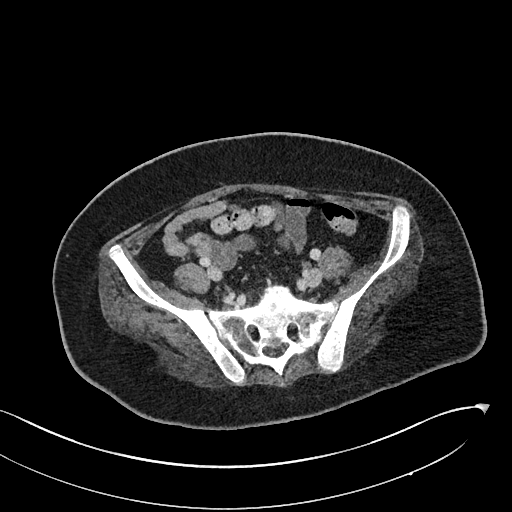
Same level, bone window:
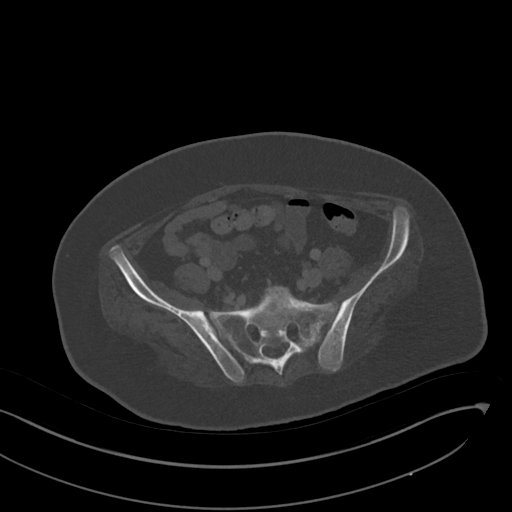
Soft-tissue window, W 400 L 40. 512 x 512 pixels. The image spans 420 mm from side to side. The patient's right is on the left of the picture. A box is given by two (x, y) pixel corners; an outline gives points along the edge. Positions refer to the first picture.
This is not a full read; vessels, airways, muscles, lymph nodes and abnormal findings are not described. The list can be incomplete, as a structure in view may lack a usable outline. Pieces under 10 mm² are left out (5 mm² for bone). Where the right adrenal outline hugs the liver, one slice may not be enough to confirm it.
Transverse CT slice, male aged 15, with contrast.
Structures:
Small intestine: outline (222, 199) (237, 205) (230, 211) (218, 213) (209, 219) (199, 220) (186, 226) (179, 233) (181, 238) (185, 239) (196, 232) (207, 232) (221, 240) (227, 240) (242, 232) (250, 232) (260, 237) (258, 245) (253, 250) (239, 253) (238, 260) (229, 269) (216, 267) (207, 256) (192, 252) (182, 256) (174, 256) (165, 251) (161, 238) (167, 223) (188, 209); (272, 198)-(313, 253); 33.8 cm²
Large intestine: (210, 205)-(276, 234); (320, 201)-(359, 236); 15.1 cm²
Bones: outline (116, 245) (119, 246) (139, 276) (154, 293) (178, 308) (186, 310) (200, 309) (203, 311) (218, 340) (243, 370) (243, 377) (239, 381) (234, 381) (225, 375) (194, 331) (181, 318) (162, 307) (147, 302) (131, 288) (110, 255) (110, 249); outline (275, 286) (286, 288) (298, 300) (314, 304) (331, 302) (334, 307) (337, 306) (330, 318) (319, 328) (319, 338) (303, 351) (292, 354) (280, 374) (269, 364) (246, 360) (227, 338) (219, 334) (210, 318) (210, 311) (252, 308) (263, 299) (268, 288) with a hole (289, 322) (299, 325) (302, 340) (300, 343) (295, 343) (286, 336) (285, 327) with a hole (250, 323) (255, 324) (260, 331) (261, 338) (258, 342) (251, 342) (246, 335) (246, 327) with a hole (276, 336) (286, 341) (289, 347) (278, 358) (267, 357) (261, 352) (265, 344) (261, 339) (272, 339); outline (398, 207) (403, 208) (408, 216) (409, 231) (405, 249) (398, 259) (376, 276) (355, 303) (347, 329) (342, 359) (338, 368) (334, 371) (324, 367) (318, 360) (318, 351) (324, 338) (341, 303) (359, 291) (379, 269) (386, 258) (391, 241) (394, 210)
Skin surface: outline (263, 132) (309, 134) (363, 146) (403, 162) (432, 183) (455, 213) (471, 249) (483, 294) (487, 326) (485, 339) (479, 350) (463, 361) (305, 419) (216, 431) (169, 425) (142, 417) (84, 379) (68, 358) (52, 287) (54, 262) (62, 238) (78, 214) (103, 188) (136, 166) (183, 146)